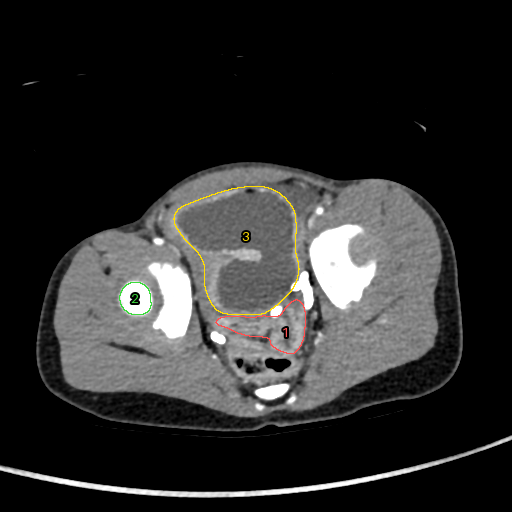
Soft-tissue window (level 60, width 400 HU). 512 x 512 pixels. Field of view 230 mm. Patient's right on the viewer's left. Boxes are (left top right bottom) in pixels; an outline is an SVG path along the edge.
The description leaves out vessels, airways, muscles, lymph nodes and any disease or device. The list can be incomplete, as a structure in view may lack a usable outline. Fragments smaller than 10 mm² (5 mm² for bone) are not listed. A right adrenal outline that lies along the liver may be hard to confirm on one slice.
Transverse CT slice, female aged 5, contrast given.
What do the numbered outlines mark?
1: large bowel
2: head of the right femur
3: small bowel
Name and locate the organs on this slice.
Head of the right femur: outline M130 282H140L144 284L149 290L151 305L149 310L143 314L128 313L123 309L120 304V292L122 288Z
Bladder: outline M171 210H173L172 223L176 231L183 241L199 258L202 269L203 292L207 302L214 313V316L210 319H205L200 312L198 295L192 268L186 254L169 237L165 231V221Z
Small bowel: outline M244 186H264L279 192L295 213V252L299 268L296 282L277 305L261 314H227L214 308L204 286L203 262L180 234L173 219L177 209L185 204Z
Large bowel: outline M295 299L303 304L305 327L301 345L294 353H286L276 349L266 337L237 333L215 322L218 318L224 316H277Z
Rectum: outline M220 327L235 335L262 342L276 352L296 359L302 358L303 362L296 372L285 377L265 382L247 381L238 375L232 367L226 352V341L218 329Z
Remaining bones: outline M155 262L161 265L166 263L173 268L179 267L189 279L191 313L185 333L182 336L169 338L161 329L153 327V323L164 305V297L158 281L148 269Z; (255 384 288 399); outline M346 224L357 225L362 229L349 240L347 252L350 260L358 267L373 261L375 270L370 282L362 290L361 297L357 301H350L342 309L336 306L322 289L312 267L309 250L313 240L322 232Z
Body surface (skin): outline M244 161L284 164L335 178L390 180L413 190L436 210L453 244L461 305V355L450 378L426 395L375 406L344 417L237 432L170 429L109 421L87 413L54 394L40 374L36 340L46 288L61 258L85 238L132 220L183 178L211 166Z